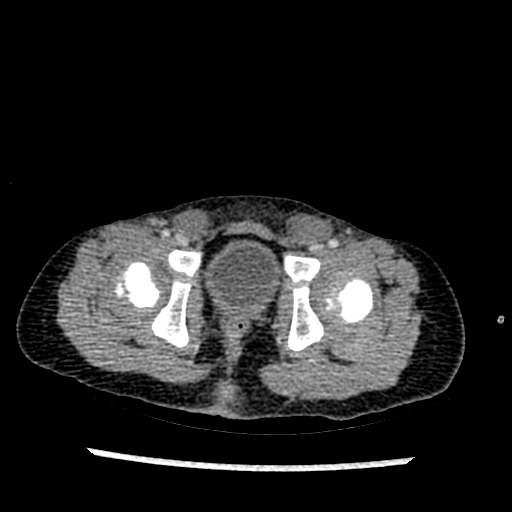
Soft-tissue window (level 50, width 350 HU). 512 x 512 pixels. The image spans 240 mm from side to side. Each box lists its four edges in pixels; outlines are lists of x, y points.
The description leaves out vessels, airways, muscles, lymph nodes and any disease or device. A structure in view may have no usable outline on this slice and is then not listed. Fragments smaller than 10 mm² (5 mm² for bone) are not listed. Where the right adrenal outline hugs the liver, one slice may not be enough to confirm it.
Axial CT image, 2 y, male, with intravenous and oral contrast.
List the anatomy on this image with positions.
| Label | Position |
|---|---|
| Right femoral head | outline (135, 261) (141, 261) (147, 266) (151, 281) (157, 290) (158, 294) (156, 300) (152, 305) (148, 307) (137, 307) (129, 304) (122, 298) (119, 292) (120, 274) (129, 264) |
| Urinary bladder | outline (236, 240) (251, 240) (262, 244) (275, 255) (279, 265) (279, 280) (275, 292) (258, 313) (218, 309) (205, 282) (206, 270) (211, 260) (222, 248) |
| Rectum | outline (232, 313) (241, 313) (247, 315) (250, 319) (251, 326) (248, 333) (241, 339) (239, 343) (239, 349) (231, 356) (227, 350) (224, 336) (220, 327) (220, 318) (224, 315) |
| Left femoral head | outline (355, 279) (362, 280) (369, 285) (372, 293) (372, 304) (369, 311) (363, 317) (354, 321) (348, 321) (344, 319) (329, 301) (329, 297) (331, 294) (341, 290) (346, 284) |
| Other bones | outline (175, 281) (183, 284) (188, 283) (190, 285) (185, 302) (184, 322) (188, 340) (186, 344) (181, 347) (171, 343) (163, 337) (156, 335) (151, 327) (158, 314) (168, 304); outline (175, 250) (195, 252) (199, 254) (199, 264) (191, 276) (184, 271) (179, 271) (175, 269) (170, 265) (168, 258) (169, 255); outline (289, 255) (315, 259) (319, 262) (319, 268) (309, 280) (302, 278) (295, 282) (285, 268) (285, 259); outline (303, 286) (307, 287) (309, 290) (307, 295) (308, 303) (321, 324) (323, 334) (317, 341) (307, 345) (300, 350) (294, 350) (288, 347) (288, 336) (292, 324) (294, 307) (293, 294) (294, 288) (300, 288) |
| Outer skin contour | outline (234, 194) (297, 200) (374, 234) (411, 244) (429, 255) (449, 282) (464, 325) (464, 351) (449, 385) (429, 399) (350, 420) (284, 418) (234, 422) (104, 393) (50, 372) (26, 356) (17, 336) (20, 307) (43, 265) (64, 243) (102, 224) (192, 200) |